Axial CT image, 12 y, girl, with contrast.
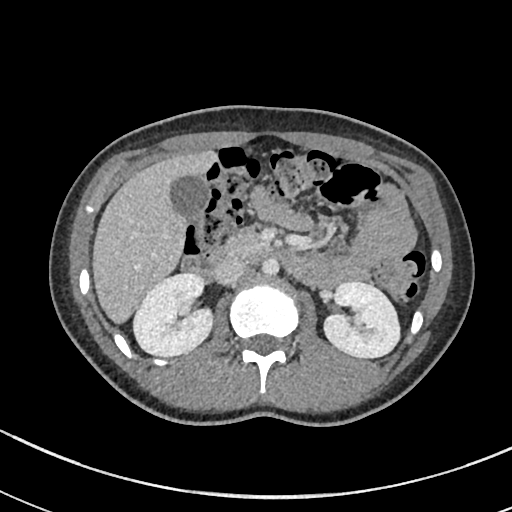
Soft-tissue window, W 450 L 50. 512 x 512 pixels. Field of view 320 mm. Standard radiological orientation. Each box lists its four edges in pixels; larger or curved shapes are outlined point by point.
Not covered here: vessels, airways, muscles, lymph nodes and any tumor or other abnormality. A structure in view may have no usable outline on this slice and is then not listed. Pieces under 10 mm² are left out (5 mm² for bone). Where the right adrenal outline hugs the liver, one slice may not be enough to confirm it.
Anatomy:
Liver: outline (210, 149) (215, 151) (215, 155) (203, 173) (176, 173) (165, 183) (167, 207) (184, 223) (177, 263) (146, 291) (123, 323) (113, 322) (98, 302) (92, 273) (94, 238) (107, 204) (118, 189) (140, 170) (162, 160). Right kidney: outline (181, 273) (199, 276) (203, 280) (204, 289) (201, 294) (189, 299) (179, 308) (177, 317) (181, 320) (190, 312) (209, 306) (212, 313) (211, 329) (207, 337) (190, 351) (172, 357) (151, 355) (136, 341) (132, 320) (141, 301) (154, 286). Gallbladder at left=167, top=174, right=209, bottom=219. Duodenum: outline (220, 246) (226, 253) (235, 256) (263, 251) (273, 251) (276, 249) (285, 249) (293, 252) (300, 259) (302, 266) (297, 272) (291, 274) (284, 269) (277, 259) (269, 256) (256, 265) (252, 265) (232, 257) (227, 257) (221, 261) (208, 276) (183, 271) (180, 268) (181, 262) (186, 256) (202, 254). Large intestine: outline (226, 146) (247, 148) (261, 165) (261, 171) (245, 197) (245, 220) (217, 245) (198, 253) (184, 254) (187, 223) (201, 215) (210, 200) (210, 187) (204, 175) (213, 163) (218, 149); outline (292, 147) (323, 150) (336, 155) (343, 161) (319, 186) (290, 199) (277, 200) (266, 189) (273, 175) (268, 164) (268, 157) (275, 150); left=373, top=249, right=427, bottom=307. Pancreas at left=223, top=232, right=265, bottom=254. Small intestine: outline (258, 184) (262, 185) (265, 191) (277, 202) (286, 204) (292, 209) (310, 218) (313, 223) (312, 228) (309, 231) (295, 231) (259, 218) (252, 210) (249, 202) (250, 192); outline (349, 162) (374, 168) (384, 180) (400, 189) (416, 225) (415, 243) (402, 253) (377, 260) (366, 280) (349, 279) (329, 289) (305, 285) (293, 275) (302, 269) (307, 252) (339, 238) (349, 242) (361, 227) (362, 213) (358, 209) (329, 204) (314, 196) (314, 191) (338, 167). Spinal canal: left=251, top=334, right=277, bottom=354. Left kidney: outline (351, 281) (370, 284) (380, 289) (397, 312) (400, 338) (395, 347) (385, 355) (375, 358) (349, 355) (334, 346) (324, 334) (323, 321) (327, 316) (341, 313) (352, 317) (355, 314) (349, 305) (339, 305) (335, 300) (336, 288). Bones at left=80, top=271, right=89, bottom=292; left=115, top=335, right=130, bottom=356; left=156, top=360, right=164, bottom=365; outline (261, 285) (275, 288) (293, 301) (297, 311) (297, 324) (288, 334) (282, 337) (267, 333) (241, 337) (232, 325) (230, 310) (237, 295) (243, 290); outline (245, 350) (253, 351) (262, 356) (280, 350) (283, 352) (285, 356) (285, 359) (283, 361) (275, 361) (269, 367) (265, 377) (264, 391) (261, 391) (260, 371) (258, 365) (253, 361) (246, 362) (242, 357) (242, 354); left=412, top=313, right=421, bottom=332; left=432, top=251, right=441, bottom=270. Skin surface at outline (237, 104) (326, 110) (381, 128) (427, 155) (445, 175) (459, 201) (471, 239) (474, 263) (473, 290) (467, 313) (450, 344) (421, 379) (399, 399) (366, 417) (327, 427) (300, 425) (271, 417) (220, 425) (170, 421) (139, 407) (114, 388) (77, 348) (58, 318) (48, 278) (52, 235) (66, 195) (90, 161) (119, 137) (152, 122) (193, 110).